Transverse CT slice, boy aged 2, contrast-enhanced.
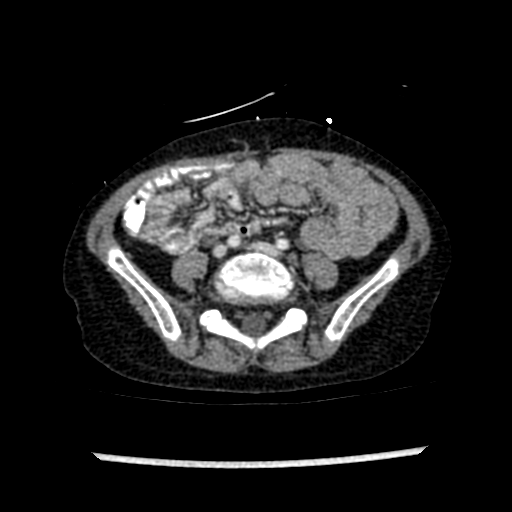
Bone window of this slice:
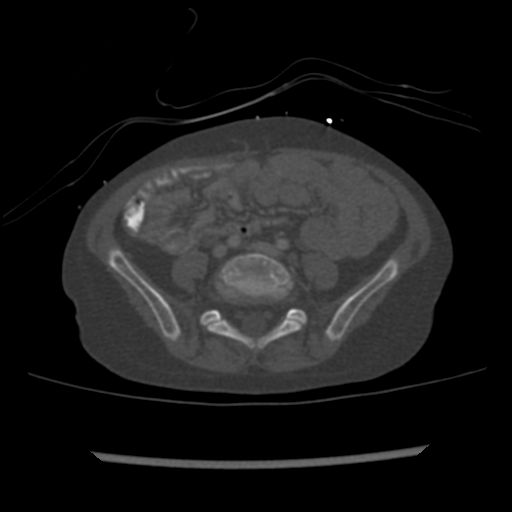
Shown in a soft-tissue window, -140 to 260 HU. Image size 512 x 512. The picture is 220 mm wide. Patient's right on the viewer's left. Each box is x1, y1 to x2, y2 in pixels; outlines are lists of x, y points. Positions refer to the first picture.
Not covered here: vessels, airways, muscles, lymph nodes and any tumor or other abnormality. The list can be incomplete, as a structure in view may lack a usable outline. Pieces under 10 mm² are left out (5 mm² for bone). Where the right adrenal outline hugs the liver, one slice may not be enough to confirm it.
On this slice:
Small bowel: outline [273, 154, 298, 154, 325, 166, 334, 160, 346, 160, 366, 169, 395, 195, 398, 216, 393, 229, 362, 259, 348, 255, 333, 261, 321, 248, 311, 249, 301, 230, 308, 218, 327, 216, 334, 211, 332, 201, 319, 187, 307, 185, 311, 199, 300, 207, 289, 207, 280, 201, 265, 206, 253, 198, 249, 185, 244, 183, 240, 193, 245, 211, 238, 213, 217, 197, 217, 218, 213, 224, 220, 227, 229, 220, 247, 224, 254, 214, 259, 218, 261, 233, 251, 236, 236, 232, 200, 233, 192, 246, 177, 256, 165, 253, 156, 244, 138, 239, 146, 221, 147, 202, 137, 190, 150, 178, 175, 166, 229, 159, 240, 162, 248, 156, 254, 157, 262, 166]; area 32.0 cm²
Large bowel: x1=121 y1=193 x2=146 y2=236; x1=261 y1=216 x2=289 y2=226; area 2.0 cm²
Bone: outline [112, 249, 118, 249, 134, 270, 167, 302, 180, 330, 176, 339, 173, 340, 163, 334, 158, 320, 146, 299, 128, 280, 108, 263, 109, 252]; outline [292, 308, 302, 310, 306, 316, 306, 320, 300, 329, 273, 339, 262, 347, 258, 347, 256, 345, 251, 348, 241, 341, 208, 330, 206, 326, 200, 322, 200, 317, 203, 313, 209, 310, 217, 310, 222, 319, 224, 319, 240, 334, 250, 338, 256, 344, 260, 338, 267, 335, 277, 327, 285, 318, 287, 312]; x1=220 y1=253 x2=292 y2=297; outline [390, 259, 394, 259, 397, 262, 398, 265, 396, 275, 374, 291, 359, 306, 341, 337, 339, 339, 331, 340, 326, 335, 325, 331, 339, 307, 349, 296, 364, 286]
Body surface (skin): outline [274, 116, 317, 122, 365, 144, 410, 176, 437, 209, 447, 230, 451, 255, 422, 344, 402, 364, 377, 377, 276, 395, 170, 389, 133, 381, 110, 370, 84, 345, 63, 279, 64, 255, 83, 208, 100, 188, 123, 170, 184, 134, 233, 120]